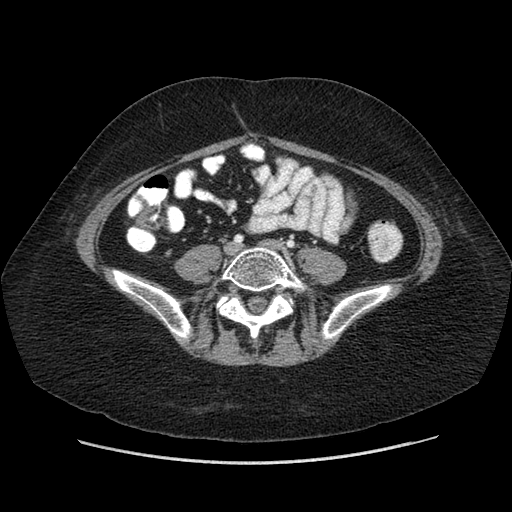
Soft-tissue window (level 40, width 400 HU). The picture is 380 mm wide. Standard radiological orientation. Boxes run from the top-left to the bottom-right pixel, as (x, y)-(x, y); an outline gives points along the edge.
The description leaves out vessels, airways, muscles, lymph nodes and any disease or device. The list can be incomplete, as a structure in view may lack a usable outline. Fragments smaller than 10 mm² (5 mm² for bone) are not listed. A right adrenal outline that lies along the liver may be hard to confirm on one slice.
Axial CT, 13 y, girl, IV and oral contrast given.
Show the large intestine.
Outline (157, 174) (163, 174) (169, 179) (170, 187) (167, 198) (181, 211) (184, 223) (173, 234) (159, 233) (153, 249) (148, 252) (141, 252) (133, 248) (126, 237) (133, 224) (128, 213) (128, 204) (138, 187) (148, 178); (368, 219)-(403, 263).
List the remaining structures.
- Small intestine: outline (186, 167) (189, 167) (193, 170) (193, 182) (197, 187) (222, 198) (231, 199) (235, 201) (237, 205) (236, 208) (233, 211) (226, 212) (216, 206) (196, 199) (190, 195) (184, 199) (175, 196) (173, 192) (174, 176) (179, 170); (201, 154)-(224, 174); outline (250, 142) (268, 153) (281, 152) (291, 156) (310, 166) (317, 174) (325, 169) (338, 177) (349, 192) (353, 212) (336, 245) (316, 237) (307, 229) (297, 231) (283, 227) (258, 236) (247, 233) (244, 225) (261, 193) (253, 176) (254, 163) (239, 149) (242, 144)
- Bones: outline (115, 270) (154, 288) (160, 289) (173, 298) (178, 303) (178, 307) (189, 325) (188, 332) (185, 337) (170, 330) (159, 316) (158, 312) (147, 301) (141, 297) (137, 297) (135, 293) (123, 290) (115, 279); outline (279, 295) (290, 305) (292, 310) (289, 313) (269, 323) (262, 324) (259, 327) (257, 335) (255, 337) (252, 336) (250, 328) (247, 325) (222, 314) (217, 306) (218, 302) (223, 297) (226, 298) (226, 302) (228, 302) (232, 298) (236, 298) (248, 315) (261, 316) (267, 311) (274, 298); (223, 248)-(301, 290); outline (382, 286) (389, 287) (389, 290) (383, 298) (367, 307) (336, 334) (331, 337) (326, 337) (323, 332) (324, 325) (330, 318) (334, 309) (343, 300) (360, 292) (373, 290)
- Skin surface: outline (210, 76) (244, 80) (303, 77) (340, 82) (382, 101) (425, 138) (511, 258) (510, 293) (497, 338) (481, 375) (466, 391) (411, 417) (356, 433) (283, 443) (226, 443) (176, 439) (134, 429) (74, 407) (34, 381) (18, 349) (2, 297) (1, 272) (4, 266) (60, 183) (114, 118) (160, 88)